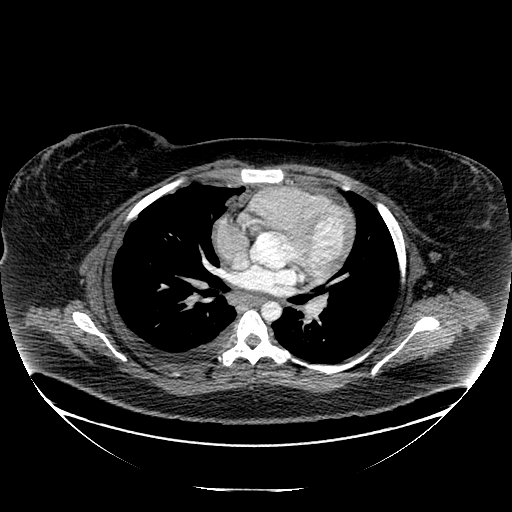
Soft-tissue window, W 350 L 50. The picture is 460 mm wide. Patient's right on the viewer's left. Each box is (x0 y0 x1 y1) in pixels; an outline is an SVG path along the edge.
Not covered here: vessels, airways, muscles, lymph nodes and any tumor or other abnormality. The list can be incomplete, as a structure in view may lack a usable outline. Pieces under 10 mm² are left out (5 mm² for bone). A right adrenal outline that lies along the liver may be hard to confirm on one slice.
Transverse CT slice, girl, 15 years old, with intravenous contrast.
Anatomy:
Right breast: outline M115 124L139 126L177 148L199 154L206 162L147 185L109 211L83 239L60 253L42 259H22L11 255L3 245L2 220L7 190L17 171L36 153L56 142L85 130Z. Right lung: outline M191 184L239 190L224 202V212L212 224L210 240L217 258L215 265L198 245L201 264L226 287L225 290L218 288V295L223 296L235 315L209 341L182 351H171L153 345L127 325L115 300L113 267L125 234L139 214L158 199Z with a hole M177 275L204 279L211 286L206 292L215 295L216 300L184 310L185 305L179 302L193 288Z with a hole M161 282L170 287L166 290L158 291L157 290Z. The heart is at outline M287 183L315 185L341 196L352 210L354 238L342 265L325 281L300 293L271 295L243 287L227 274L213 244L212 231L221 214L245 193Z. Spinal canal at (244 333 260 346). Left lung at outline M349 193L368 201L390 234L398 263L395 299L375 337L359 351L337 361H311L289 351L277 339L273 323L286 308H292L303 316L298 318L303 334L305 326L313 321L321 328L323 326L321 314L332 301L331 287L351 276L349 271L338 273L357 236V215Z. The left breast is at outline M320 141L421 144L460 154L491 169L502 184L508 212L511 266L507 280L495 288L479 285L387 191L342 169L307 163L305 154Z. Bones: outline M74 312L85 314L93 323L94 326L104 335L111 346L118 353L121 354L125 358V360L117 356L99 335L91 333L79 327L73 319Z; outline M178 181L177 185L163 193L142 208L135 215L131 217L128 216L132 209L143 198L168 184Z; outline M249 310H253L265 325L270 344L288 352L290 356L284 362L278 363L272 357L265 355L260 357L253 364L247 358L240 355L236 357L229 365L224 363L222 358L223 354L236 345L238 340L236 335L238 324L243 315Z with a hole M251 332L256 334L261 339L253 350L244 342L245 338Z; (241 170 282 182); outline M364 355H366L365 357L352 366L331 373H327L320 370H314L293 360H297L299 362H303L305 364L313 366H342L349 364Z; outline M406 339L407 340L402 347L385 361L373 374L372 371L374 367L385 357L393 352Z; outline M379 204L384 206L389 211L398 224L402 234L405 254V266L403 274L393 237L379 211Z; outline M423 317H433L439 323L438 328L433 330L417 331L409 337L415 324Z. Skin surface at outline M113 124L139 126L176 144L222 138L410 142L456 152L487 167L499 176L505 191L504 198L507 199L511 224V288L495 347L478 378L464 391H445L370 417L269 425H213L141 415L59 381L32 375L17 348L2 296L1 220L6 190L16 173L41 150L71 134Z; (63 411 70 416); (431 411 442 419).